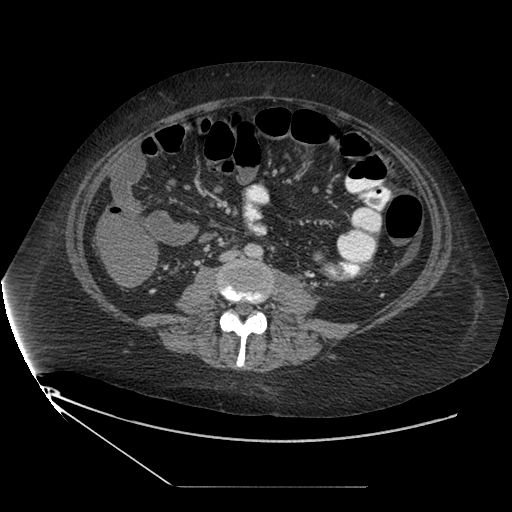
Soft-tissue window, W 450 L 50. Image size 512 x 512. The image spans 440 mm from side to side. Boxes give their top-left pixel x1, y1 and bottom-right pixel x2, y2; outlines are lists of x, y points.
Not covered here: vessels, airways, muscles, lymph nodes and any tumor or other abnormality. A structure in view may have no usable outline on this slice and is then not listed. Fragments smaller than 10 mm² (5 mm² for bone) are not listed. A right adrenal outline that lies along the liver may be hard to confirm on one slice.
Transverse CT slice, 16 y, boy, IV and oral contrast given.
Outlined structures:
[{"structure": "large intestine", "location": ["outline [109, 202, 115, 203, 137, 223, 152, 238, 158, 251, 157, 265, 152, 275, 129, 287, 120, 286, 113, 281, 93, 249, 96, 224]", "x1=383 y1=188 x2=425 y2=247"]},
{"structure": "small intestine", "location": ["outline [268, 106, 317, 110, 342, 130, 361, 132, 389, 158, 388, 185, 391, 191, 381, 212, 381, 229, 373, 262, 363, 275, 346, 281, 330, 280, 319, 268, 307, 262, 315, 250, 332, 261, 338, 259, 336, 239, 350, 227, 350, 216, 360, 205, 360, 201, 344, 189, 346, 164, 327, 143, 307, 146, 292, 141, 288, 136, 275, 141, 258, 136, 264, 157, 258, 180, 270, 196, 268, 207, 261, 213, 268, 226, 263, 237, 256, 237, 244, 228, 241, 186, 236, 176, 207, 170, 203, 164, 202, 137, 193, 130, 185, 134, 174, 156, 158, 154, 147, 158, 139, 179, 130, 186, 146, 215, 162, 209, 178, 224, 196, 225, 198, 230, 192, 239, 180, 245, 162, 243, 112, 196, 109, 182, 114, 164, 147, 135, 183, 121, 223, 118, 234, 109, 251, 118, 255, 112]"]},
{"structure": "bones", "location": ["outline [226, 312, 235, 313, 242, 323, 244, 323, 250, 315, 253, 315, 257, 312, 261, 312, 266, 319, 266, 328, 262, 333, 257, 334, 251, 332, 247, 336, 245, 343, 245, 359, 244, 364, 242, 366, 236, 365, 241, 337, 233, 330, 224, 331, 219, 323, 221, 316]", "outline [228, 287, 232, 288, 236, 293, 250, 292, 253, 295, 255, 293, 260, 294, 263, 297, 263, 299, 257, 302, 252, 302, 249, 300, 230, 300, 226, 298, 220, 291, 222, 288]"]},
{"structure": "skin surface", "location": ["outline [254, 60, 303, 62, 354, 76, 399, 103, 437, 143, 471, 201, 507, 288, 503, 319, 487, 361, 470, 375, 437, 391, 381, 411, 339, 419, 230, 415, 154, 399, 75, 373, 37, 377, 26, 363, 12, 332, 1, 297, 0, 282, 62, 169, 106, 117, 149, 86, 193, 68]"]}]